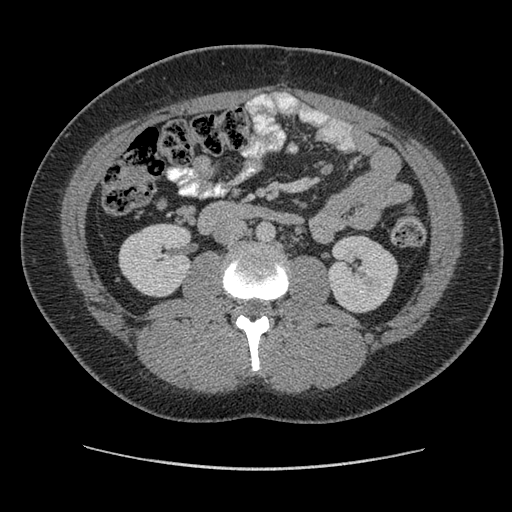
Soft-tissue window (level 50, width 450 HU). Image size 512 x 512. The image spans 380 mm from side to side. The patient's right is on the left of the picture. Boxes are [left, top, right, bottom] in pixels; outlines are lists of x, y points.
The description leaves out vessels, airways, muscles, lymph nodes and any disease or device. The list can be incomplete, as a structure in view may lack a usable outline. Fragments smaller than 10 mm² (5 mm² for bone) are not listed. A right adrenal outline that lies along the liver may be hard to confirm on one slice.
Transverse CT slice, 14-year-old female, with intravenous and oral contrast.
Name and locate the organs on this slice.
| Structure | Location |
|---|---|
| Duodenum | outline 217,201 233,201 249,205 260,205 283,212 297,214 302,218 302,221 285,222 266,217 234,216 220,223 211,232 203,233 198,226 200,215 209,204 |
| Small intestine | outline 263,90 287,92 312,108 362,130 397,152 400,167 394,179 409,185 413,194 405,201 387,207 371,229 344,228 328,245 317,243 309,235 309,219 329,198 364,175 368,161 362,152 345,152 327,142 314,140 316,130 312,126 286,114 277,117 295,150 276,155 250,180 219,197 193,198 178,193 167,173 172,166 188,166 195,156 207,156 215,164 211,176 213,184 227,182 239,172 242,150 250,139 252,127 245,103 |
| Large intestine | outline 237,106 244,109 249,123 249,139 242,148 218,155 196,150 186,164 170,163 167,166 143,207 123,214 110,214 104,209 102,176 140,131 167,121 220,113; [390, 214, 426, 247] |
| Right kidney | outline 162,223 179,225 187,230 186,243 167,247 162,252 169,255 185,255 189,264 172,292 160,296 148,296 141,293 120,271 118,253 128,237 144,228 |
| Left kidney | outline 350,235 371,238 391,252 398,265 395,281 387,298 379,306 363,313 349,311 342,306 334,296 329,281 330,269 335,262 333,247 339,239 |
| Skeleton | outline 232,263 236,264 236,268 234,270 236,273 240,272 240,275 244,276 244,279 248,278 245,282 247,284 250,282 263,282 269,276 275,275 277,267 279,266 285,272 288,282 287,289 280,296 268,300 256,297 235,297 223,286 225,270; outline 240,315 246,317 252,323 262,316 265,316 268,319 269,327 260,335 258,344 259,369 257,370 252,369 251,354 249,344 247,342 247,336 244,330 238,327 235,323 |
| Outer skin contour | outline 228,44 327,50 365,60 393,73 421,91 450,118 473,150 491,188 501,227 503,263 495,301 487,319 469,345 444,370 410,393 371,413 331,423 292,423 261,417 194,423 153,415 118,397 77,361 41,313 28,287 20,252 24,207 44,156 65,126 99,94 137,70 188,50 |